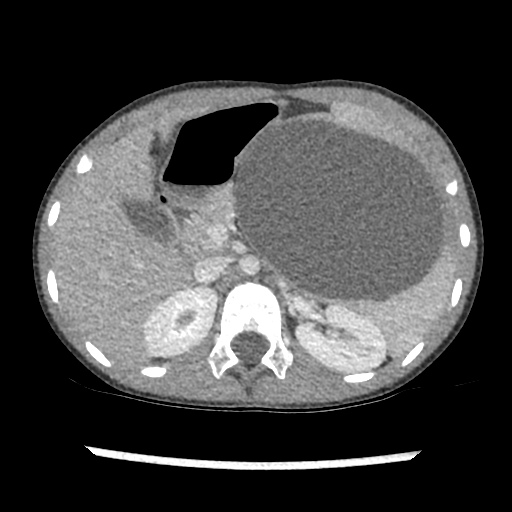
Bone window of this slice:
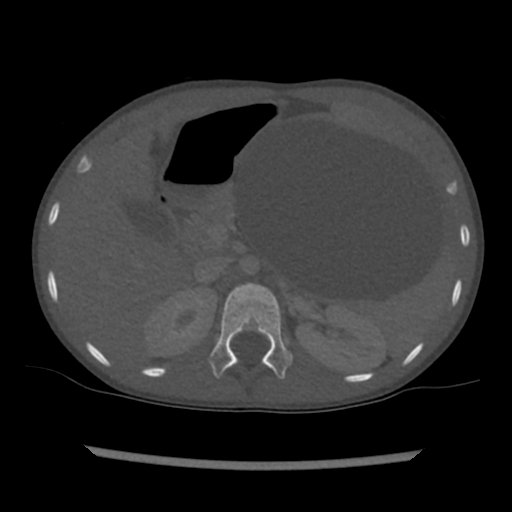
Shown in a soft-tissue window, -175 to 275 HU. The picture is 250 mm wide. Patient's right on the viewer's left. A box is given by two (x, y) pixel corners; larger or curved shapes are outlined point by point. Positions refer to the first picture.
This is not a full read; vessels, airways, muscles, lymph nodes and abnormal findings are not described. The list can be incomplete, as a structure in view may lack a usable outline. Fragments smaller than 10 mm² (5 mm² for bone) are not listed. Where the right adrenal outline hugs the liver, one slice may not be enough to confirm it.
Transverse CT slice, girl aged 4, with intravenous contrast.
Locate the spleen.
Outline (333, 101) (353, 102) (375, 110) (407, 132) (434, 165) (451, 205) (456, 235) (456, 270) (449, 297) (430, 329) (397, 359) (389, 355) (387, 336) (373, 319) (348, 305) (308, 297) (280, 277) (249, 244) (236, 219) (236, 172) (251, 143) (276, 121) (309, 112) (328, 112); 91.5 cm².
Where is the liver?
Outline (202, 105) (211, 107) (182, 117) (164, 145) (160, 143) (159, 134) (155, 133) (150, 152) (153, 158) (150, 166) (151, 195) (147, 198) (120, 192) (113, 197) (125, 223) (137, 236) (160, 248) (189, 253) (198, 260) (193, 267) (195, 283) (167, 293) (143, 320) (141, 343) (145, 355) (152, 359) (151, 364) (124, 366) (108, 358) (87, 338) (62, 302) (54, 265) (58, 219) (75, 185) (109, 146) (165, 112); 45.9 cm².
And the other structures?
Spinal canal: (231, 330)-(268, 360)
Gallbladder: (115, 194)-(179, 246); 4.9 cm²
Stomach: outline (260, 99) (278, 101) (283, 107) (282, 113) (244, 149) (223, 195) (189, 209) (158, 184) (172, 138) (183, 120) (215, 108); 18.0 cm²
Pancreas: (182, 200)-(234, 251); 3.9 cm²
Duodenum: outline (158, 191) (166, 192) (190, 211) (185, 216) (180, 226) (178, 225) (172, 212) (166, 206) (155, 200) (154, 196); 1.2 cm²
Right kidney: outline (198, 285) (209, 286) (217, 292) (213, 320) (205, 338) (191, 350) (175, 357) (164, 359) (148, 355) (143, 342) (143, 327) (148, 316) (171, 294); 9.6 cm²
Left kidney: outline (329, 305) (339, 305) (353, 310) (379, 328) (385, 338) (386, 354) (377, 366) (362, 372) (341, 373) (319, 362) (300, 345) (295, 336) (295, 328) (307, 320) (311, 320) (316, 329) (325, 335) (332, 337) (341, 335) (342, 329) (323, 317); 9.8 cm²
Bones: (47, 270)-(58, 302); (48, 201)-(60, 225); (77, 155)-(91, 173); (85, 341)-(110, 366); (141, 366)-(166, 377); outline (248, 282) (267, 288) (275, 296) (279, 306) (281, 339) (292, 355) (291, 363) (285, 369) (285, 376) (282, 379) (262, 363) (261, 359) (269, 349) (270, 342) (264, 334) (255, 329) (244, 329) (231, 339) (230, 347) (238, 361) (226, 368) (219, 377) (213, 374) (208, 361) (216, 338) (221, 332) (222, 312) (228, 294) (237, 286); (344, 371)-(373, 382); (402, 342)-(423, 365); (446, 180)-(457, 194); (451, 279)-(462, 306); (459, 224)-(470, 246)
Skin surface: outline (333, 79) (376, 84) (415, 103) (447, 135) (467, 171) (481, 218) (483, 256) (475, 297) (453, 340) (427, 368) (401, 387) (356, 405) (323, 411) (174, 407) (138, 399) (99, 379) (54, 332) (40, 304) (34, 280) (32, 245) (36, 217) (44, 194) (65, 158) (117, 110) (167, 86) (201, 80) (288, 84)